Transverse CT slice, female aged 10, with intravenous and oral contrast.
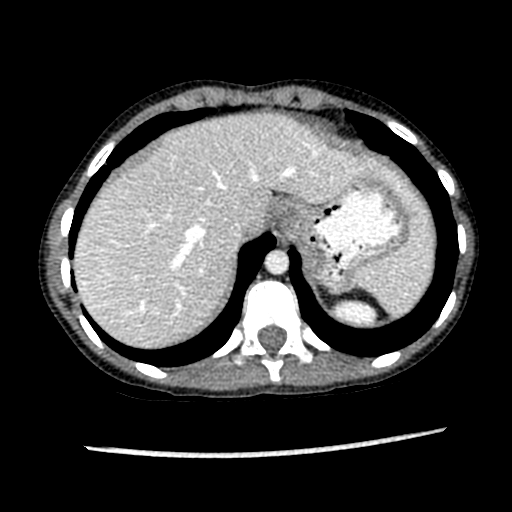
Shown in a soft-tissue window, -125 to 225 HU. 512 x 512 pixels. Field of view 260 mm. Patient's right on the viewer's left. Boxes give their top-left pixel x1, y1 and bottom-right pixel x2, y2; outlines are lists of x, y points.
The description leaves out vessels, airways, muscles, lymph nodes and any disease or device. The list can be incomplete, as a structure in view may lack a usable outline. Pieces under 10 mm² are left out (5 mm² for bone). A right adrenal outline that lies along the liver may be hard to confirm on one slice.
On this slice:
| Organ or tissue | Where |
|---|---|
| Right lung | outline [192, 110, 203, 110, 204, 113, 197, 119, 174, 125, 162, 131, 110, 169, 85, 209, 74, 241, 72, 242, 70, 239, 70, 229, 74, 212, 89, 181, 103, 166, 108, 164, 108, 157, 114, 149, 139, 126, 152, 118, 170, 112, 189, 112]; outline [266, 234, 270, 234, 275, 239, 275, 244, 263, 256, 259, 268, 247, 285, 243, 293, 239, 317, 229, 336, 212, 353, 179, 365, 155, 365, 123, 355, 98, 334, 100, 330, 118, 343, 137, 350, 163, 350, 193, 339, 210, 326, 228, 304, 238, 277, 238, 263, 242, 248]; 16.4 cm² |
| Liver | outline [254, 112, 289, 116, 304, 124, 329, 147, 358, 152, 381, 162, 415, 192, 421, 205, 406, 211, 391, 189, 371, 178, 356, 181, 321, 203, 274, 190, 269, 196, 262, 226, 242, 240, 237, 248, 229, 284, 221, 302, 196, 333, 156, 348, 129, 345, 113, 337, 88, 311, 74, 275, 76, 240, 88, 209, 107, 184, 147, 158, 166, 132, 201, 120]; 101.0 cm² |
| Spinal canal | x1=259 y1=326 x2=285 y2=350 |
| Esophagus | x1=271 y1=219 x2=285 y2=236 |
| Stomach | outline [366, 181, 380, 185, 395, 199, 405, 217, 404, 234, 395, 247, 357, 263, 351, 270, 350, 289, 334, 294, 315, 277, 307, 247, 292, 235, 284, 219, 274, 213, 272, 203, 284, 196, 308, 206, 321, 206]; 21.5 cm² |
| Left lung | outline [348, 111, 377, 120, 415, 148, 447, 193, 457, 234, 457, 259, 451, 289, 439, 314, 416, 339, 378, 355, 349, 353, 321, 339, 302, 316, 290, 277, 289, 252, 294, 250, 299, 256, 301, 276, 318, 306, 338, 324, 356, 330, 384, 328, 406, 317, 421, 302, 434, 280, 440, 240, 430, 203, 390, 155, 368, 145, 348, 118]; 23.5 cm² |
| Left kidney | x1=333 y1=300 x2=376 y2=325; 2.1 cm² |
| Spleen | outline [418, 208, 426, 212, 433, 234, 431, 274, 416, 303, 401, 316, 393, 316, 369, 291, 354, 281, 354, 269, 368, 260, 398, 250, 406, 238, 410, 215]; 12.0 cm² |
| Bones | x1=61 y1=208 x2=73 y2=235; x1=61 y1=259 x2=69 y2=286; x1=80 y1=316 x2=101 y2=346; x1=88 y1=144 x2=112 y2=174; x1=136 y1=363 x2=165 y2=378; x1=215 y1=330 x2=242 y2=356; outline [267, 281, 278, 282, 291, 291, 300, 322, 300, 334, 308, 328, 327, 345, 326, 349, 319, 349, 302, 337, 304, 352, 311, 356, 310, 361, 306, 361, 294, 353, 280, 353, 280, 349, 287, 339, 287, 333, 275, 323, 269, 323, 257, 332, 257, 340, 264, 349, 264, 353, 247, 354, 243, 352, 242, 347, 245, 341, 243, 321, 247, 309, 247, 296, 255, 285]; x1=263 y1=360 x2=281 y2=381; x1=373 y1=352 x2=399 y2=367; x1=389 y1=122 x2=416 y2=143; x1=436 y1=293 x2=455 y2=325; x1=438 y1=170 x2=453 y2=193; x1=458 y1=226 x2=465 y2=252 |
| Skin surface | outline [286, 79, 329, 81, 373, 96, 411, 122, 450, 164, 471, 207, 478, 236, 475, 272, 458, 319, 432, 351, 405, 371, 370, 385, 317, 396, 262, 395, 221, 401, 168, 395, 111, 377, 76, 347, 54, 317, 42, 293, 38, 274, 39, 246, 56, 198, 102, 132, 121, 113, 146, 96, 192, 80, 261, 84] |